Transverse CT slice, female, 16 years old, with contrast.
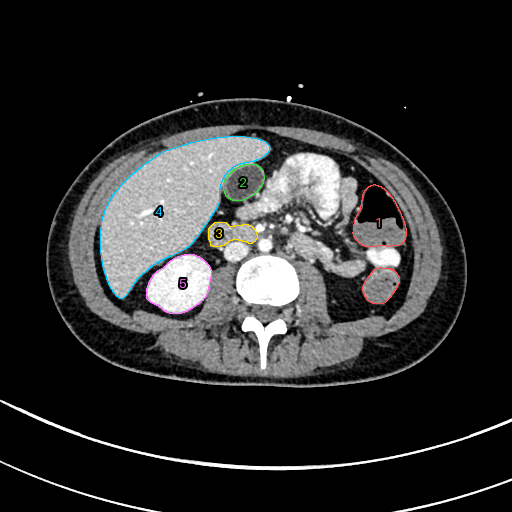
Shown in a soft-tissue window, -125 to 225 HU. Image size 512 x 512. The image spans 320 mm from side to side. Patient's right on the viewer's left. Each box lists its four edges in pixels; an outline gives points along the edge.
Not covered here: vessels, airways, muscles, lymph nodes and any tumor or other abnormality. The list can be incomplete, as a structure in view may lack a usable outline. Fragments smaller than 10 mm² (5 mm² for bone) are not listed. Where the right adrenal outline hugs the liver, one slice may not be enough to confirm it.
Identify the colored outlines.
1: large bowel
2: gallbladder
3: duodenum
4: liver
5: right kidney
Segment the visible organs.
Liver at outline (226, 136) (257, 138) (270, 148) (263, 157) (238, 164) (227, 172) (220, 185) (216, 209) (188, 247) (151, 266) (123, 298) (116, 296) (106, 279) (100, 253) (101, 220) (114, 192) (132, 173) (159, 153) (190, 142). Right kidney at outline (184, 254) (199, 256) (209, 265) (211, 276) (207, 294) (203, 300) (187, 311) (169, 313) (146, 298) (146, 288) (150, 278) (157, 270) (173, 258). Duodenum: left=208, top=222, right=257, bottom=246. Gallbladder: left=223, top=164, right=264, bottom=200. Small bowel: outline (299, 152) (325, 154) (340, 165) (342, 178) (350, 175) (356, 179) (355, 193) (358, 199) (349, 214) (348, 224) (339, 229) (334, 227) (344, 217) (340, 204) (334, 214) (323, 220) (307, 201) (301, 199) (294, 199) (278, 210) (256, 219) (238, 219) (234, 214) (235, 209) (256, 200) (268, 177) (281, 167) (285, 158); outline (296, 231) (326, 245) (333, 253) (332, 261) (335, 264) (344, 262) (350, 257) (350, 250) (344, 241) (347, 237) (362, 248) (393, 247) (399, 252) (401, 260) (395, 268) (390, 266) (373, 266) (368, 263) (365, 269) (357, 275) (343, 277) (324, 269) (322, 262) (317, 258) (304, 258) (296, 254) (290, 247) (287, 239). The large bowel is at outline (373, 184) (381, 186) (390, 194) (401, 213) (406, 228) (406, 236) (399, 245) (364, 246) (353, 236) (354, 219) (360, 209) (362, 194) (368, 186); left=362, top=267, right=399, bottom=303. Bone: outline (266, 255) (285, 260) (292, 266) (297, 276) (298, 294) (291, 301) (282, 305) (247, 302) (236, 289) (238, 273) (242, 266) (253, 258); outline (247, 317) (254, 317) (260, 322) (264, 328) (268, 324) (277, 319) (283, 320) (286, 325) (286, 331) (284, 333) (275, 333) (270, 337) (266, 348) (266, 364) (264, 368) (262, 368) (260, 365) (260, 346) (255, 332) (252, 330) (244, 331) (241, 327) (243, 321). Body surface (skin): outline (222, 98) (288, 100) (346, 118) (394, 146) (437, 189) (461, 234) (467, 262) (467, 283) (455, 322) (426, 357) (398, 373) (345, 385) (210, 385) (124, 369) (93, 353) (70, 330) (56, 308) (46, 273) (46, 244) (60, 201) (88, 164) (127, 130) (171, 110).